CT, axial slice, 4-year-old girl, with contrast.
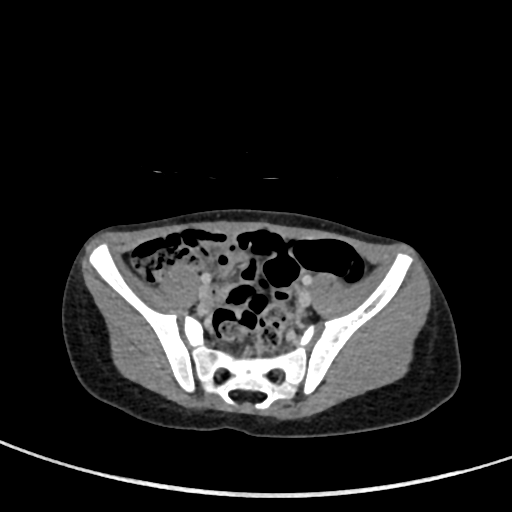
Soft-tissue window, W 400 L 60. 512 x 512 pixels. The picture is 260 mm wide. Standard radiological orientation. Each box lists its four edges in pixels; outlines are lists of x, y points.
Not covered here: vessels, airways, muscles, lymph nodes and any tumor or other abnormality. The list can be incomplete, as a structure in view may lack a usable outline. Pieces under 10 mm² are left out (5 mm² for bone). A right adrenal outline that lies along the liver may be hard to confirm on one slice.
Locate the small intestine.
Outline (185, 227) (253, 227) (270, 231) (267, 248) (271, 255) (259, 264) (260, 273) (269, 286) (269, 300) (256, 316) (251, 339) (220, 343) (206, 329) (204, 321) (212, 308) (212, 274) (206, 271) (198, 251) (183, 242) (180, 230) with a hole (241, 261) (249, 264) (236, 276) (229, 277) (227, 274).
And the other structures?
- Large intestine: outline (172, 232) (177, 232) (182, 243) (196, 251) (203, 262) (203, 269) (199, 272) (182, 265) (174, 265) (165, 271) (161, 281) (152, 284) (147, 283) (133, 268) (129, 253) (134, 247) (152, 238); outline (272, 232) (287, 239) (336, 238) (347, 241) (361, 254) (365, 271) (356, 283) (347, 283) (331, 273) (303, 272) (293, 285) (295, 317) (283, 333) (280, 346) (271, 352) (258, 354) (255, 341) (257, 319) (271, 299) (271, 287) (262, 274) (261, 264) (273, 254) (269, 248)
- Skeleton: outline (103, 244) (107, 247) (112, 261) (126, 285) (147, 307) (161, 314) (175, 315) (180, 339) (189, 355) (193, 379) (193, 389) (191, 391) (183, 388) (176, 379) (161, 342) (149, 322) (101, 276) (91, 263) (90, 256) (92, 252); outline (186, 316) (200, 324) (202, 345) (205, 348) (221, 352) (234, 360) (272, 359) (303, 348) (305, 369) (302, 378) (296, 384) (290, 384) (294, 389) (291, 397) (277, 398) (266, 408) (258, 408) (256, 405) (268, 397) (259, 389) (243, 387) (230, 389) (227, 395) (232, 403) (228, 403) (217, 392) (208, 391) (205, 382) (198, 375) (193, 355) (193, 351) (198, 346) (189, 342) (185, 332) with a hole (220, 366) (228, 368) (235, 376) (224, 385) (214, 388) (211, 377) (215, 369) with a hole (273, 367) (280, 367) (286, 373) (286, 381) (280, 387) (274, 386) (262, 376); left=300, top=326, right=313, bottom=345; outline (398, 254) (409, 256) (411, 262) (395, 293) (380, 310) (353, 332) (335, 355) (318, 384) (312, 391) (306, 393) (304, 387) (309, 360) (314, 346) (325, 329) (325, 323) (357, 309) (382, 282)
- Outer skin contour: outline (216, 209) (300, 213) (392, 238) (413, 248) (441, 288) (455, 326) (461, 371) (451, 397) (430, 414) (410, 423) (363, 433) (302, 439) (161, 427) (135, 419) (93, 397) (72, 369) (62, 331) (64, 287) (80, 248) (94, 233) (110, 226)